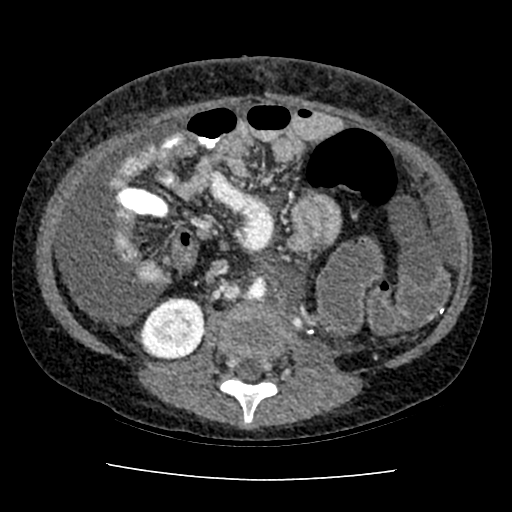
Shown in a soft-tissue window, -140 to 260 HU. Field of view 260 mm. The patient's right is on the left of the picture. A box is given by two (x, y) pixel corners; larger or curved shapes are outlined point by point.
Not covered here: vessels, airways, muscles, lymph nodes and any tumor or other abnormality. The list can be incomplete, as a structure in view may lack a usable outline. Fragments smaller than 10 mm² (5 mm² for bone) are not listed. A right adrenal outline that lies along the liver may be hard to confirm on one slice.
Transverse CT slice, male, 4 years old, contrast-enhanced.
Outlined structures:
- Small intestine: outline (258, 103) (299, 105) (344, 120) (341, 126) (310, 142) (292, 161) (274, 161) (269, 146) (257, 140) (243, 161) (250, 177) (227, 175) (240, 188) (267, 201) (285, 238) (290, 235) (291, 205) (301, 190) (307, 188) (331, 197) (342, 213) (338, 236) (329, 247) (314, 256) (292, 252) (275, 236) (257, 254) (246, 255) (238, 248) (233, 236) (241, 217) (236, 211) (215, 201) (207, 189) (191, 200) (182, 199) (156, 182) (148, 168) (128, 184) (159, 196) (166, 202) (169, 212) (161, 218) (139, 214) (135, 221) (135, 242) (139, 250) (156, 261) (172, 280) (163, 284) (139, 282) (131, 267) (120, 263) (112, 254) (110, 225) (114, 199) (106, 184) (109, 176) (127, 155) (173, 133) (193, 112) (215, 106) (246, 108)
- Right kidney: outline (177, 298) (189, 298) (199, 306) (204, 319) (202, 338) (191, 352) (182, 357) (165, 359) (154, 356) (142, 346) (140, 340) (141, 327) (153, 309) (163, 302)
- Large intestine: outline (180, 225) (189, 228) (195, 235) (198, 242) (198, 252) (195, 263) (187, 273) (182, 275) (175, 272) (172, 265) (170, 253) (170, 239) (174, 230); outline (348, 125) (361, 126) (375, 132) (391, 148) (400, 184) (393, 197) (383, 206) (375, 207) (346, 189) (316, 189) (308, 180) (306, 157) (309, 149); outline (358, 235) (372, 236) (379, 243) (390, 284) (398, 280) (398, 267) (407, 272) (419, 272) (443, 263) (450, 281) (449, 294) (429, 324) (415, 331) (389, 336) (379, 336) (363, 323) (350, 336) (333, 334) (321, 326) (315, 299) (318, 275) (331, 253) (341, 243)
- Bones: outline (230, 379) (238, 380) (242, 383) (250, 385) (257, 385) (262, 382) (269, 382) (275, 386) (277, 391) (273, 395) (261, 399) (253, 411) (251, 420) (249, 422) (246, 422) (244, 420) (244, 410) (239, 400) (234, 395) (225, 392) (220, 388) (220, 386) (225, 381)
- Skin surface: outline (236, 56) (303, 59) (372, 78) (423, 110) (452, 141) (469, 168) (490, 233) (492, 267) (489, 295) (479, 333) (467, 360) (451, 383) (430, 399) (380, 421) (317, 437) (282, 441) (209, 439) (157, 429) (122, 417) (54, 381) (30, 353) (14, 308) (12, 247) (22, 199) (46, 151) (74, 119) (114, 89) (178, 64)